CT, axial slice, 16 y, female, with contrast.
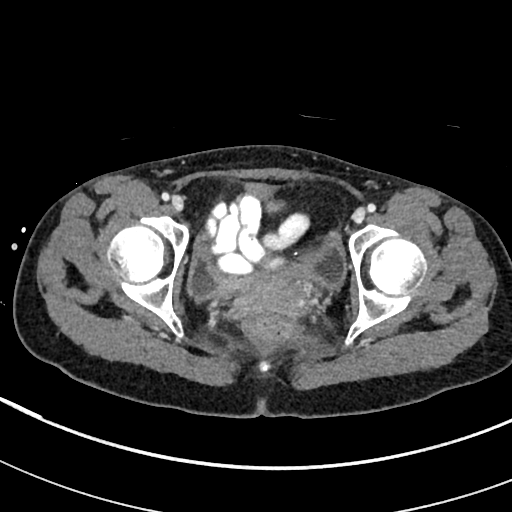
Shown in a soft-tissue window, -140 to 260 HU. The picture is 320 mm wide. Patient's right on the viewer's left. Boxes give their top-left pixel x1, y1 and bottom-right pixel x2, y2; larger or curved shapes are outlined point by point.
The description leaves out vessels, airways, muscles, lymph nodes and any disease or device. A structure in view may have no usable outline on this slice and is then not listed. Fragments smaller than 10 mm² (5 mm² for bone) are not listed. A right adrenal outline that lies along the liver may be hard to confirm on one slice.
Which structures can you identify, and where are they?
- Small intestine: outline [241, 192, 248, 192, 264, 202, 283, 198, 287, 204, 287, 208, 280, 213, 261, 214, 258, 238, 267, 230, 278, 227, 294, 211, 307, 213, 310, 225, 299, 240, 283, 252, 286, 262, 282, 267, 231, 277, 218, 268, 204, 238, 203, 225, 212, 207, 223, 200, 229, 204]
- Urinary bladder: outline [197, 244, 201, 244, 205, 247, 217, 271, 226, 278, 240, 280, 256, 273, 259, 274, 259, 278, 244, 289, 230, 295, 205, 301, 193, 300, 188, 293, 187, 280, 192, 254]; x1=243 y1=182 x2=282 y2=199; x1=297 y1=238 x2=346 y2=289
- Rectum: x1=244 y1=315 x2=301 y2=354
- Uterus and cervix: x1=231 y1=273 x2=302 y2=316
- Right femoral head: outline [131, 226, 147, 227, 163, 243, 163, 266, 154, 276, 144, 281, 136, 282, 124, 279, 111, 267, 107, 258, 108, 247, 112, 239, 120, 231]
- Left femoral head: outline [392, 239, 402, 239, 417, 245, 422, 251, 427, 265, 421, 283, 417, 288, 405, 295, 389, 294, 380, 290, 369, 275, 372, 252, 383, 242]
- Other bones: outline [161, 216, 168, 216, 176, 223, 185, 226, 188, 231, 188, 240, 173, 279, 171, 296, 173, 311, 183, 325, 180, 337, 157, 314, 129, 297, 121, 286, 125, 280, 129, 284, 144, 285, 156, 279, 163, 280, 172, 273, 175, 256, 173, 244, 159, 230, 140, 221, 143, 217]; outline [369, 224, 392, 229, 397, 234, 394, 237, 383, 237, 364, 250, 359, 268, 361, 284, 367, 291, 375, 290, 380, 294, 385, 293, 396, 296, 407, 295, 410, 299, 401, 311, 366, 328, 349, 343, 345, 344, 344, 341, 348, 337, 350, 328, 357, 319, 359, 312, 359, 290, 349, 249, 349, 240, 352, 234]
- Skin surface: outline [248, 144, 280, 144, 327, 154, 434, 188, 474, 210, 510, 251, 510, 367, 424, 401, 376, 413, 323, 419, 286, 416, 228, 419, 154, 407, 105, 393, 69, 377, 26, 348, 14, 324, 12, 296, 26, 243, 51, 206, 77, 186, 114, 170, 202, 150]